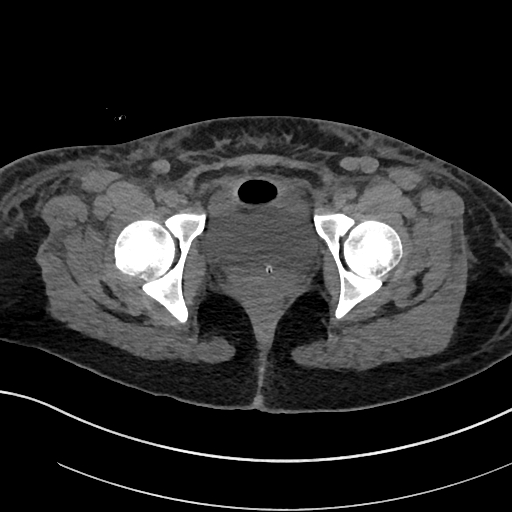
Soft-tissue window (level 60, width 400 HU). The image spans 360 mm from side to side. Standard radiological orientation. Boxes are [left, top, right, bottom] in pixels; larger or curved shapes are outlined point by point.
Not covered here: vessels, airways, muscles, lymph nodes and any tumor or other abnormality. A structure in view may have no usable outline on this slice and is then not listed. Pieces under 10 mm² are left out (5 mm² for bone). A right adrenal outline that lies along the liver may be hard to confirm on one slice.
Axial CT image, 15 y, girl.
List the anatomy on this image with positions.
| Label | Position |
|---|---|
| Right femoral head | outline 136,220 150,220 161,224 170,233 174,241 175,254 171,266 163,275 151,281 143,281 125,275 114,264 115,242 121,231 |
| Urinary bladder | outline 254,176 279,180 288,193 288,199 280,206 281,213 313,228 318,252 314,264 304,276 227,275 211,265 205,249 210,224 214,220 225,220 237,209 231,194 234,183 |
| Uterus and cervix | [229, 276, 303, 296] |
| Rectum | [245, 296, 282, 325] |
| Left femoral head | outline 368,219 380,220 393,227 403,246 399,263 386,275 378,279 365,278 353,272 347,265 343,255 343,243 347,234 357,224 |
| Other bones | outline 182,213 203,214 205,216 203,229 191,241 183,265 181,292 187,310 187,318 183,322 143,289 147,282 160,278 172,266 176,254 176,246 174,238 167,229 165,222 168,218; outline 331,214 343,214 351,218 354,222 337,239 339,245 338,257 342,267 347,272 351,271 362,278 379,279 381,281 381,285 373,293 356,303 339,318 336,317 335,314 340,296 340,275 338,267 327,242 317,232 314,223 314,216 |
| Outer skin contour | outline 232,116 298,116 373,130 440,158 509,198 511,356 452,385 396,403 358,411 269,413 255,409 212,409 191,405 121,385 41,349 0,340 1,166 43,150 119,144 195,122 |